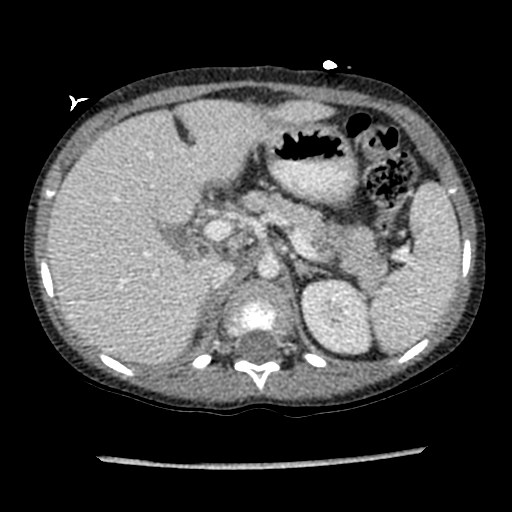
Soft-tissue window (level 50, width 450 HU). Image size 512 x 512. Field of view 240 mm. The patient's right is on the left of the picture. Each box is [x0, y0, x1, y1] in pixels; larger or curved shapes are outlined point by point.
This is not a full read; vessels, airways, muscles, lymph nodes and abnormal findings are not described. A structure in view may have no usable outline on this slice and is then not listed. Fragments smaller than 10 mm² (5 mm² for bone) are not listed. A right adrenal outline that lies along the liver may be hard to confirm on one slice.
Axial CT image, girl, 5 years old, with intravenous and oral contrast.
Structures:
The spinal canal is at [244, 332, 272, 363]. Liver at outline 294,99 322,102 334,110 326,117 281,120 268,125 254,139 237,180 212,184 186,219 176,226 162,229 163,238 182,256 195,259 210,252 219,252 234,266 213,290 199,326 182,353 170,362 140,364 124,361 94,344 64,312 51,278 48,257 52,202 77,154 114,126 171,106 206,100 234,100 270,107. Spleen: outline 426,181 443,188 455,216 458,249 454,282 445,306 426,332 407,348 389,352 382,347 374,331 371,301 380,285 405,267 412,257 412,204 418,189. Stomach: outline 320,123 328,123 336,128 355,154 356,184 348,205 320,204 303,199 282,187 272,173 267,153 271,131 280,125 307,126. Pancreas at outline 244,191 276,196 295,204 323,222 365,231 373,240 386,265 380,280 370,288 363,286 356,276 343,269 326,251 308,247 295,230 266,215 246,209 240,197. Large intestine: outline 354,110 368,112 394,126 417,166 417,179 411,195 393,220 385,226 380,224 375,206 363,186 364,160 344,128 346,118. Left kidney at outline 334,279 344,279 349,282 366,302 371,341 363,351 343,353 320,345 313,338 304,321 302,303 306,288 316,282. Skeleton at [41, 262, 53, 295]; [101, 355, 131, 375]; [193, 354, 210, 368]; [233, 302, 273, 329]; outline 241,360 245,360 256,365 261,365 272,361 276,363 279,368 276,371 271,371 266,377 263,386 259,388 253,378 247,372 237,370 234,367; [305, 354, 325, 367]; [399, 340, 427, 362]; [462, 240, 470, 275]. Outer skin contour: outline 264,65 299,69 331,67 380,80 414,100 445,134 473,182 485,231 483,291 467,333 449,354 416,377 373,397 334,406 256,405 218,411 189,411 129,395 90,379 71,366 47,336 26,280 24,231 27,209 48,156 85,109 122,86 181,69.